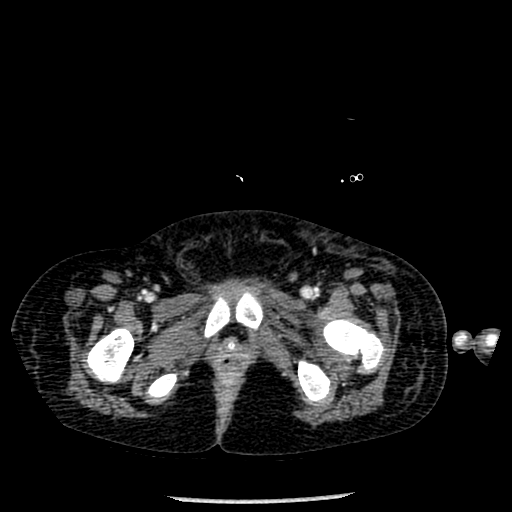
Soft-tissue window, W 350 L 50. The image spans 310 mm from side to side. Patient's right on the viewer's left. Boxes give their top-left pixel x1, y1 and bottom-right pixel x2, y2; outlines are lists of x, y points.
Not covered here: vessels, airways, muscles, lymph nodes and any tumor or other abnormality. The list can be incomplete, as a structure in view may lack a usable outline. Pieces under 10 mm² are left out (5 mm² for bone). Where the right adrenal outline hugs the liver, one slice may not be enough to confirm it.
Pediatric CT, axial slice, girl, 8 years old, with intravenous contrast.
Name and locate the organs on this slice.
- Right proximal femur: x1=88 y1=328 x2=134 y2=381
- Left proximal femur: outline [338, 319, 345, 320, 359, 326, 371, 332, 378, 338, 382, 350, 378, 361, 371, 369, 365, 370, 362, 367, 362, 353, 360, 351, 353, 354, 339, 351, 334, 349, 325, 339, 323, 334, 324, 327, 331, 320]
- Other bones: x1=148 y1=374 x2=176 y2=396; outline [220, 298, 226, 303, 229, 310, 229, 319, 214, 333, 209, 336, 206, 336, 206, 322, 212, 309]; x1=236 y1=293 x2=262 y2=328; x1=298 y1=361 x2=329 y2=400
- Outer skin contour: outline [225, 210, 269, 210, 325, 226, 395, 254, 425, 278, 441, 303, 454, 343, 441, 393, 422, 419, 405, 431, 362, 443, 294, 455, 245, 456, 220, 449, 176, 454, 127, 447, 80, 433, 53, 411, 32, 379, 13, 332, 16, 311, 34, 282, 49, 268, 70, 256, 127, 246, 178, 220]